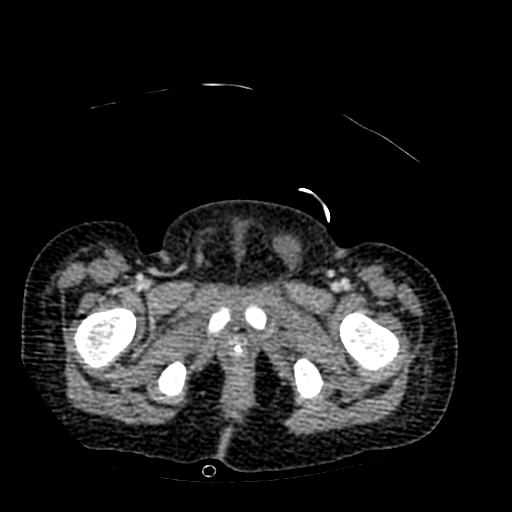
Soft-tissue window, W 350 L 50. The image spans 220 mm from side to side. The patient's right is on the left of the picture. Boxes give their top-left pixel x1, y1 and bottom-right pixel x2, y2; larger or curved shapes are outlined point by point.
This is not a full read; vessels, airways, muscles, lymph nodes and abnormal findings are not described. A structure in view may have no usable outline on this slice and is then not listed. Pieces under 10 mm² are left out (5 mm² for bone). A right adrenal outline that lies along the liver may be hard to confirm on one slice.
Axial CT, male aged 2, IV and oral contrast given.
Outlined structures:
[{"structure": "upper right femur", "location": ["x1=76 y1=309 x2=135 y2=366"]},
{"structure": "prostate gland", "location": ["x1=227 y1=336 x2=248 y2=359"]},
{"structure": "gonad", "location": ["x1=272 y1=235 x2=300 y2=254"]},
{"structure": "upper left femur", "location": ["x1=340 y1=314 x2=397 y2=371"]},
{"structure": "remaining bones", "location": ["x1=158 y1=362 x2=186 y2=395", "x1=209 y1=308 x2=229 y2=331", "x1=246 y1=307 x2=266 y2=328", "x1=294 y1=359 x2=322 y2=397"]},
{"structure": "body surface (skin)", "location": ["outline [231, 199, 262, 200, 298, 208, 319, 219, 344, 242, 377, 242, 395, 247, 431, 272, 448, 300, 455, 321, 457, 364, 447, 407, 426, 435, 401, 447, 325, 465, 270, 473, 244, 473, 213, 463, 177, 463, 95, 448, 81, 441, 61, 421, 36, 386, 21, 349, 24, 287, 28, 272, 43, 247, 62, 231, 91, 221, 120, 223, 142, 241, 154, 243, 184, 212, 203, 204]"]}]